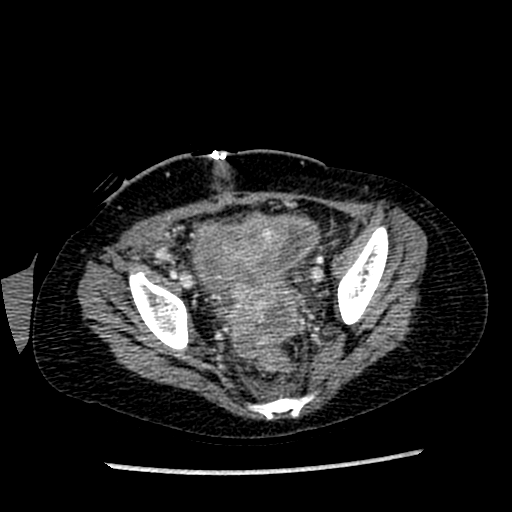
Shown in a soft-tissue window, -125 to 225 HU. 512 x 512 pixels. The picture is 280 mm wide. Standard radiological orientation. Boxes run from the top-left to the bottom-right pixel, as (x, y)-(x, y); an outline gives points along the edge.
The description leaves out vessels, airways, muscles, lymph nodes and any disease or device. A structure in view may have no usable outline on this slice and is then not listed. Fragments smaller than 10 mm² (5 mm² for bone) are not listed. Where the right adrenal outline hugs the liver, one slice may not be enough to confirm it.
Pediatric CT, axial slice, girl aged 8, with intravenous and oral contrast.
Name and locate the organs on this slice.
Rectum: (251, 334)-(293, 375); 4.0 cm²
Bones: outline (139, 272) (142, 272) (148, 281) (177, 297) (184, 305) (188, 334) (185, 347) (176, 349) (169, 346) (158, 338) (145, 323) (135, 304) (130, 288) (130, 276); outline (306, 397) (312, 397) (303, 404) (296, 415) (292, 415) (293, 410) (290, 408) (279, 412) (272, 411) (272, 416) (268, 418) (253, 407) (257, 405) (260, 406) (269, 404) (279, 399) (286, 398) (300, 401) (302, 398); outline (381, 227) (385, 230) (387, 236) (387, 253) (378, 286) (374, 290) (363, 313) (356, 321) (348, 324) (343, 320) (339, 309) (337, 295) (339, 284) (363, 251) (372, 234)
Skin surface: outline (250, 149) (293, 152) (333, 166) (391, 178) (414, 189) (441, 210) (469, 242) (485, 277) (487, 318) (472, 353) (446, 376) (379, 409) (328, 427) (270, 439) (220, 439) (185, 433) (79, 401) (54, 388) (12, 332) (1, 300) (1, 281) (21, 271) (43, 272) (64, 243) (93, 217) (108, 193) (122, 179) (180, 154)